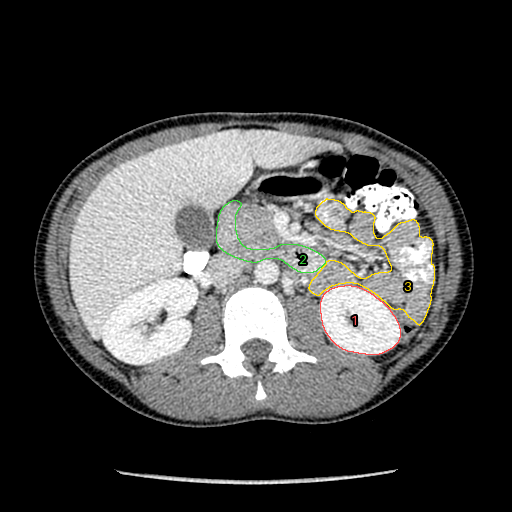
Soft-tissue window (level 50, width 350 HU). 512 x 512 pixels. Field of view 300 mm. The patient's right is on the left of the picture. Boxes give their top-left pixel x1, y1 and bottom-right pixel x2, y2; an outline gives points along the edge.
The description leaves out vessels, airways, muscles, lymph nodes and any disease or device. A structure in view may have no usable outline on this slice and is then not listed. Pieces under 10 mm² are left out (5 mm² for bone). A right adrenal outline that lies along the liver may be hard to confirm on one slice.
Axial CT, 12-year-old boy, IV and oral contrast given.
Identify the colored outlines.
1: left kidney
2: duodenum
3: small intestine
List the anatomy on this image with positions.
Spinal canal: outline [250, 338, 261, 338, 269, 343, 270, 350, 264, 359, 260, 361, 252, 361, 244, 355, 241, 346, 246, 340]
Liver: outline [236, 128, 320, 138, 338, 144, 339, 148, 280, 168, 255, 166, 241, 189, 212, 211, 195, 204, 179, 207, 173, 228, 182, 250, 180, 272, 147, 282, 118, 299, 105, 317, 99, 338, 94, 339, 76, 306, 69, 271, 72, 230, 88, 196, 108, 173, 136, 156]
Gallbladder: outline [187, 206, 201, 208, 206, 211, 211, 218, 213, 227, 213, 240, 211, 244, 204, 250, 195, 250, 185, 245, 180, 240, 176, 231, 174, 221, 176, 215, 181, 208]
Stomach: outline [271, 172, 300, 174, 320, 173, 325, 177, 327, 185, 320, 195, 314, 197, 279, 200, 256, 200, 251, 198, 248, 195, 251, 183, 256, 178]
Pancreas: outline [246, 206, 258, 206, 269, 213, 277, 232, 277, 242, 274, 245, 269, 247, 253, 247, 243, 241, 238, 231, 237, 216, 239, 210]
Duodenum: outline [232, 200, 237, 200, 241, 203, 235, 215, 235, 229, 237, 237, 244, 246, 251, 249, 268, 249, 280, 244, 298, 244, 321, 254, 325, 258, 325, 263, 316, 271, 300, 272, 277, 258, 266, 258, 257, 262, 251, 262, 239, 259, 223, 251, 216, 242, 218, 215, 222, 207]
Small intestine: outline [326, 198, 340, 201, 352, 212, 372, 213, 375, 217, 373, 232, 377, 238, 398, 223, 414, 219, 419, 226, 419, 235, 432, 240, 434, 280, 431, 300, 419, 325, 402, 309, 391, 308, 357, 283, 332, 285, 319, 295, 309, 290, 311, 280, 328, 260, 341, 262, 361, 278, 391, 269, 380, 246, 367, 245, 347, 232, 330, 229, 316, 217, 316, 207]
Large intestine: outline [186, 251, 207, 252, 208, 257, 204, 267, 197, 272, 187, 273, 184, 270, 183, 266, 183, 255]; outline [349, 152, 369, 154, 391, 166, 418, 200, 420, 208, 416, 214, 395, 222, 386, 232, 380, 233, 376, 228, 377, 215, 374, 211, 350, 209, 344, 194, 336, 187, 323, 167, 329, 160]; outline [401, 312, 418, 329, 417, 333, 406, 343, 401, 342, 402, 329, 399, 321, 399, 314]
Right kidney: outline [170, 278, 190, 279, 197, 287, 197, 300, 185, 317, 192, 325, 187, 343, 173, 354, 149, 363, 129, 364, 116, 358, 102, 339, 106, 321, 114, 307, 138, 290]
Left kidney: outline [344, 285, 357, 286, 370, 292, 390, 309, 400, 328, 399, 340, 392, 348, 379, 354, 358, 353, 342, 349, 330, 339, 322, 325, 320, 301, 326, 291]
Bones: outline [245, 288, 270, 292, 277, 298, 283, 309, 285, 332, 289, 343, 295, 350, 313, 357, 314, 361, 298, 361, 289, 369, 278, 371, 269, 358, 272, 345, 266, 339, 252, 337, 240, 346, 243, 354, 242, 365, 247, 372, 245, 375, 232, 377, 227, 375, 217, 362, 203, 362, 205, 358, 215, 356, 224, 349, 224, 318, 230, 299]; x1=256 y1=387 x2=265 y2=399
Skin surface: outline [196, 112, 307, 112, 353, 120, 379, 130, 422, 154, 452, 187, 471, 237, 473, 279, 469, 300, 457, 328, 437, 356, 381, 405, 351, 419, 325, 425, 279, 421, 252, 421, 213, 428, 169, 425, 144, 417, 117, 401, 86, 376, 57, 342, 40, 308, 34, 281, 36, 237, 55, 190, 79, 162, 121, 134, 155, 120]